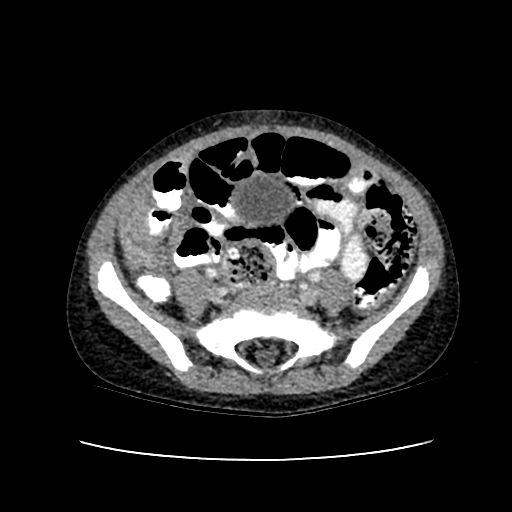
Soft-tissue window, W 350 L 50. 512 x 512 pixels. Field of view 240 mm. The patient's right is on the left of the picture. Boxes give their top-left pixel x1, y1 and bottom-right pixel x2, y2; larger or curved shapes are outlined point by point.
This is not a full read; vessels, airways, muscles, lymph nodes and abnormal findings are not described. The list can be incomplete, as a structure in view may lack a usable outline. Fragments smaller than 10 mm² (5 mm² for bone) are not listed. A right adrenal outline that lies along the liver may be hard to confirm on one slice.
Axial CT, 3 y, male, contrast-enhanced.
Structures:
- Small intestine: outline [266, 129, 324, 140, 378, 171, 378, 175, 362, 189, 354, 219, 368, 254, 358, 276, 350, 279, 337, 268, 326, 266, 283, 281, 277, 276, 278, 258, 273, 249, 266, 242, 255, 239, 228, 244, 221, 251, 217, 265, 181, 269, 171, 275, 146, 267, 128, 271, 119, 237, 119, 215, 134, 191, 163, 162, 175, 155, 223, 138] with a hole [260, 172, 282, 180, 296, 197, 294, 209, 281, 221, 267, 227, 246, 223, 232, 205, 235, 187, 246, 177]
- Large intestine: x1=134 y1=271 x2=172 y2=305; x1=221 y1=241 x2=277 y2=290; outline [380, 175, 412, 207, 419, 222, 420, 236, 413, 264, 395, 294, 375, 312, 357, 317, 351, 309, 352, 285, 366, 269, 370, 253, 356, 219, 364, 190]
- Urinary bladder: x1=234 y1=175 x2=293 y2=225
- Skeleton: outline [105, 262, 111, 263, 119, 282, 130, 299, 145, 314, 167, 328, 180, 341, 184, 353, 191, 363, 187, 369, 177, 369, 154, 335, 135, 316, 105, 295, 98, 288, 98, 272]; outline [241, 310, 252, 310, 267, 316, 290, 312, 300, 319, 314, 322, 329, 336, 334, 337, 333, 343, 318, 354, 299, 357, 291, 365, 282, 369, 281, 367, 298, 351, 299, 346, 294, 341, 274, 335, 261, 335, 241, 340, 234, 345, 234, 351, 257, 370, 252, 371, 231, 358, 209, 350, 196, 334, 214, 321, 232, 318]; outline [420, 267, 424, 268, 428, 275, 428, 289, 425, 295, 401, 313, 377, 338, 364, 360, 357, 366, 352, 367, 346, 362, 346, 360, 355, 341, 365, 331, 383, 319, 400, 302, 412, 282, 418, 268]
- Outer skin contour: outline [236, 110, 290, 110, 333, 120, 392, 157, 431, 195, 451, 241, 459, 306, 455, 329, 446, 348, 436, 362, 417, 378, 371, 399, 312, 413, 271, 417, 187, 405, 135, 393, 104, 381, 83, 362, 70, 336, 66, 304, 75, 253, 93, 211, 118, 177, 163, 138, 202, 118]